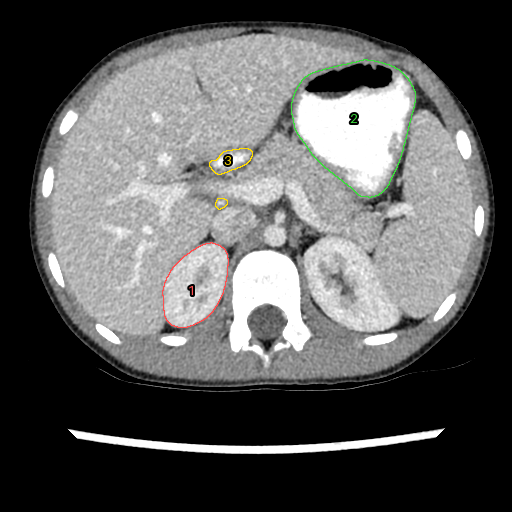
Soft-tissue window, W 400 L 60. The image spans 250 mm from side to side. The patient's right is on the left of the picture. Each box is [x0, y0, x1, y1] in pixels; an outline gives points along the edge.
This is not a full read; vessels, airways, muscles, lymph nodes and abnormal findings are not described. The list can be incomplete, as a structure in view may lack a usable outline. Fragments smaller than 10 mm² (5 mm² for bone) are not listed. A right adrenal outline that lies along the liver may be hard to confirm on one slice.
Transverse CT slice, male aged 8, IV contrast given.
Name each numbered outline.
1: right kidney
2: stomach
3: duodenum
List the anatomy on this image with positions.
- Spinal canal: outline 263,304 271,304 276,306 281,311 284,319 284,325 281,331 277,335 269,339 260,338 249,323 249,317 253,310
- Liver: outline 248,35 297,38 355,52 361,57 306,73 255,145 232,146 213,158 193,161 185,167 182,179 186,194 193,200 210,204 213,215 206,233 170,266 163,277 160,288 163,325 147,335 131,335 108,327 79,304 58,257 52,204 62,151 98,91 120,72 161,54
- Spleen: outline 419,110 428,110 436,116 459,154 471,189 473,223 469,252 457,281 427,315 416,318 402,312 390,297 374,265 374,257 386,228 396,220 415,215 416,210 405,194 403,170 412,119
- Stomach: outline 363,59 399,69 415,91 414,107 397,167 387,187 371,197 358,195 311,154 297,134 291,114 294,92 305,76
- Pancreas: outline 277,134 300,143 322,168 354,194 366,212 381,221 380,233 370,252 345,236 339,227 328,224 315,214 298,181 272,175 238,181 238,174 252,162 262,145
- Duodenum: outline 239,148 248,148 252,151 252,156 246,164 221,174 217,174 211,169 209,166 209,162 211,160 215,160 223,151; [215, 198, 227, 209]
- Left adrenal gland: [304, 227, 315, 234]
- Right kidney: outline 210,242 220,245 227,253 227,276 223,293 213,311 203,320 187,327 171,325 166,320 163,310 162,290 166,277 184,255
- Left kidney: outline 328,235 347,238 367,254 385,292 401,313 401,319 395,326 377,332 353,330 330,318 317,305 310,292 303,257 309,246
- Skeleton: [42, 167, 54, 196]; [48, 253, 64, 286]; [59, 110, 77, 134]; [95, 323, 120, 343]; [161, 335, 186, 346]; outline 263,250 282,254 295,266 299,280 301,320 310,334 299,350 291,344 275,350 278,343 287,342 282,334 287,318 282,309 271,303 256,306 246,320 251,334 248,345 259,346 268,357 267,361 250,349 241,348 235,352 230,344 230,327 234,320 233,274 246,255; [364, 333, 396, 345]; [433, 293, 455, 320]; [456, 130, 471, 159]; [473, 206, 484, 235]
- Outer skin contour: outline 229,21 327,24 395,44 417,58 448,88 477,131 490,171 494,207 493,236 483,275 469,305 453,327 425,354 396,373 370,381 328,385 192,388 151,383 115,369 94,353 64,322 46,291 32,251 29,207 38,150 57,107 91,68 120,46 173,28